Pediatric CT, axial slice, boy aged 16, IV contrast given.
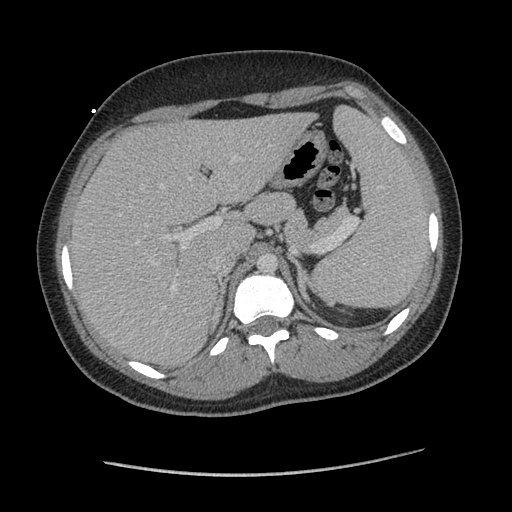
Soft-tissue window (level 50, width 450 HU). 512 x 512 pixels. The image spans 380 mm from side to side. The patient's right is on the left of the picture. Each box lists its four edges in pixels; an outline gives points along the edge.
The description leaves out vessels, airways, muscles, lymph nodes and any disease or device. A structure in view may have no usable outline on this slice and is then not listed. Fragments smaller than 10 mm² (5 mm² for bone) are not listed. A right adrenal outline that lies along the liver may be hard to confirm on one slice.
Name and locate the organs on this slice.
Spinal canal: left=256, top=316, right=276, bottom=334
Liver: outline (286, 113) (317, 115) (269, 178) (244, 200) (243, 212) (254, 235) (215, 285) (213, 312) (200, 349) (187, 361) (161, 364) (136, 359) (116, 348) (98, 332) (88, 316) (72, 259) (72, 231) (78, 203) (109, 146) (125, 130) (141, 124) (171, 120) (231, 121)
Spleen: outline (341, 105) (368, 118) (388, 137) (409, 165) (423, 198) (427, 236) (425, 257) (405, 296) (388, 305) (338, 301) (319, 291) (314, 281) (317, 266) (347, 243) (366, 218) (361, 174) (333, 125) (335, 111)
Stomach: outline (309, 129) (319, 130) (326, 138) (327, 152) (325, 158) (313, 174) (303, 183) (290, 188) (273, 188) (270, 184) (270, 180) (299, 138)
Pancreas: outline (340, 206) (346, 207) (348, 211) (347, 217) (338, 227) (316, 245) (308, 249) (300, 249) (286, 236) (284, 232) (284, 226) (297, 208) (300, 207) (303, 210) (305, 222) (309, 228) (312, 228)
Large intestine: outline (331, 139) (335, 139) (339, 143) (342, 150) (342, 161) (333, 188) (334, 204) (329, 210) (321, 212) (317, 210) (314, 204) (313, 191) (316, 180) (321, 170) (327, 163) (329, 141)
Left adrenal gland: outline (286, 252) (302, 263) (317, 291) (324, 298) (333, 301) (335, 303) (334, 305) (332, 306) (327, 303) (307, 286) (305, 287) (311, 300) (309, 302) (305, 302) (302, 299) (297, 285) (298, 267) (287, 257)
Skeleton: left=61, top=246, right=72, bottom=287; outline (131, 361) (136, 361) (145, 364) (162, 374) (163, 376) (159, 378) (146, 376) (134, 369) (129, 363); outline (222, 338) (227, 338) (228, 340) (225, 348) (222, 352) (212, 355) (210, 353) (211, 349); left=234, top=275, right=293, bottom=324; outline (282, 329) (284, 329) (288, 333) (288, 337) (286, 339) (279, 340) (275, 344) (273, 361) (270, 359) (266, 349) (261, 344) (251, 344) (248, 342) (248, 338) (251, 335) (255, 334) (267, 337) (274, 332); left=316, top=327, right=337, bottom=340; outline (385, 117) (391, 120) (402, 132) (405, 137) (404, 143) (395, 140) (386, 131) (382, 124) (382, 120); outline (405, 309) (408, 309) (408, 313) (405, 319) (393, 331) (386, 333) (385, 332) (388, 324) (391, 320); left=429, top=214, right=438, bottom=250
Outer skin contour: outline (240, 50) (295, 50) (350, 62) (373, 77) (422, 124) (439, 147) (457, 193) (461, 216) (461, 257) (455, 289) (441, 330) (427, 350) (403, 369) (370, 387) (337, 397) (288, 403) (224, 417) (154, 411) (129, 403) (98, 386) (80, 370) (64, 347) (50, 317) (38, 275) (36, 243) (40, 220) (50, 189) (68, 154) (95, 110) (119, 86) (145, 70) (172, 60)